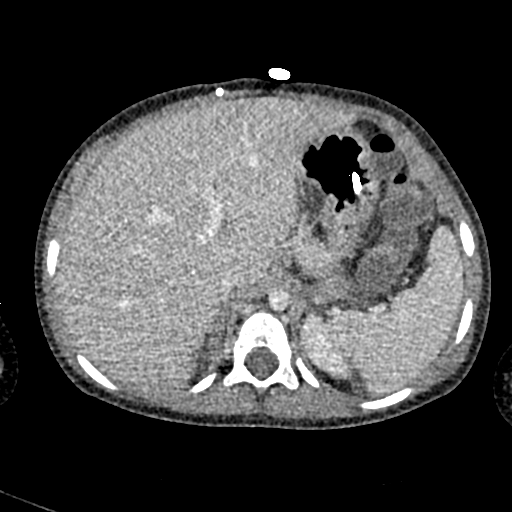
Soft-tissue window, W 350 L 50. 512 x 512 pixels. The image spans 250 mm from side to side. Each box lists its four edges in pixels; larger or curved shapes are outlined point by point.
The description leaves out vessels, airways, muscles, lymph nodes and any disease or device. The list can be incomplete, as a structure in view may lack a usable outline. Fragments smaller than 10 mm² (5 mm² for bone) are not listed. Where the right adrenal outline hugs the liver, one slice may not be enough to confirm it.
Pediatric CT, axial slice, male aged 3, contrast given.
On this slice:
| Structure | Location |
|---|---|
| Liver | outline (264, 97) (291, 99) (340, 110) (350, 114) (353, 120) (312, 136) (298, 152) (295, 184) (299, 212) (295, 224) (290, 233) (276, 244) (273, 259) (264, 273) (255, 281) (234, 287) (226, 294) (206, 334) (190, 379) (174, 387) (154, 388) (113, 377) (79, 347) (66, 324) (60, 301) (62, 243) (78, 196) (99, 164) (122, 142) (146, 126) (200, 106) |
| Right adrenal gland | left=213, top=315, right=224, bottom=346 |
| Spinal canal | outline (260, 347) (270, 350) (275, 355) (277, 361) (275, 370) (269, 375) (265, 376) (259, 376) (250, 372) (246, 366) (247, 354) (251, 350) |
| Pancreas | outline (297, 235) (311, 236) (318, 240) (324, 246) (332, 265) (332, 272) (328, 276) (323, 278) (315, 278) (306, 274) (300, 268) (294, 254) (294, 238) |
| Left adrenal gland | left=296, top=298, right=306, bottom=328 |
| Stomach | outline (333, 131) (351, 133) (365, 145) (377, 168) (378, 187) (373, 211) (363, 227) (359, 242) (340, 261) (353, 280) (353, 294) (344, 299) (316, 303) (310, 298) (310, 288) (330, 277) (334, 273) (334, 264) (328, 251) (322, 197) (302, 174) (298, 162) (303, 148) (311, 139) |
| Left kidney | outline (308, 314) (317, 315) (325, 324) (349, 366) (351, 375) (348, 378) (337, 377) (323, 371) (316, 366) (305, 353) (300, 340) (300, 332) (304, 319) |
| Spleen | outline (441, 225) (453, 235) (462, 266) (461, 296) (451, 330) (433, 359) (410, 381) (389, 392) (373, 392) (330, 331) (327, 321) (344, 311) (369, 315) (382, 312) (399, 293) (414, 287) (426, 270) (432, 237) |
| Large intestine | outline (378, 132) (392, 138) (403, 157) (404, 172) (431, 197) (432, 209) (417, 227) (417, 249) (395, 281) (384, 290) (370, 291) (361, 286) (357, 267) (384, 225) (378, 215) (378, 206) (387, 187) (368, 144) (370, 137) |
| Skeleton | left=48, top=241, right=58, bottom=272; outline (80, 357) (86, 359) (111, 383) (112, 387) (107, 387) (94, 379) (80, 364); left=194, top=376, right=213, bottom=391; outline (259, 313) (270, 315) (283, 328) (290, 349) (289, 364) (297, 381) (294, 388) (287, 387) (278, 381) (266, 386) (257, 386) (249, 381) (238, 381) (228, 385) (224, 381) (234, 367) (234, 345) (240, 335) (242, 326) (251, 316) with a hole (256, 345) (267, 346) (279, 360) (278, 368) (263, 381) (256, 379) (243, 364) (245, 355); left=297, top=360, right=317, bottom=385; left=364, top=389, right=409, bottom=408; left=456, top=302, right=471, bottom=340; left=460, top=224, right=473, bottom=254 |
| Outer skin contour | left=1, top=324, right=17, bottom=401; outline (251, 77) (288, 83) (316, 82) (365, 92) (386, 100) (423, 127) (455, 171) (483, 227) (491, 270) (491, 297) (477, 358) (467, 374) (448, 393) (402, 415) (356, 427) (208, 427) (155, 419) (111, 405) (77, 387) (58, 364) (42, 330) (36, 306) (34, 252) (48, 195) (68, 159) (99, 126) (145, 98) (193, 84); left=494, top=348, right=510, bottom=420 |